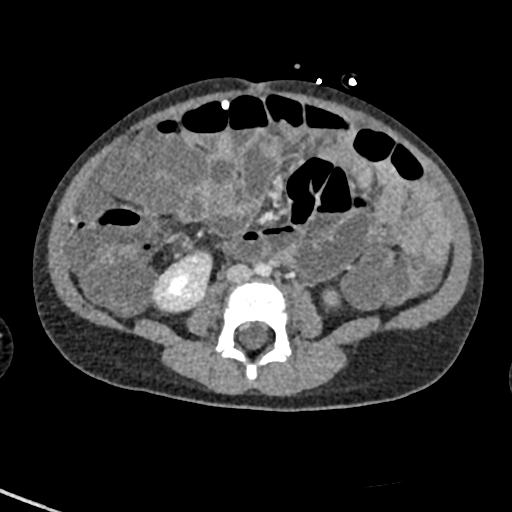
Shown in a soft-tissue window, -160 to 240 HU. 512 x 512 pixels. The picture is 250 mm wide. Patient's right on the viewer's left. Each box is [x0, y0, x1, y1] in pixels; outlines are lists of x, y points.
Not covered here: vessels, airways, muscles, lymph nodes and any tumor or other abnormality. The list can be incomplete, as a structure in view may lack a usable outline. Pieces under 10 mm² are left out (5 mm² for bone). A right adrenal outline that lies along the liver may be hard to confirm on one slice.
Transverse CT slice, male, 3 years old, contrast given.
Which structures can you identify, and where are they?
| Label | Position |
|---|---|
| Small intestine | [148, 215, 166, 229]; outline 245,93 294,96 338,112 356,125 383,130 407,146 430,174 451,224 445,266 408,253 396,244 372,242 337,274 313,281 279,259 265,262 234,259 223,250 224,240 207,222 178,219 175,215 190,190 208,177 209,155 217,149 218,141 229,126 231,99; [177, 240, 194, 252]; 81.1 cm² |
| Large intestine | outline 218,98 228,103 228,120 215,149 207,155 205,178 189,189 175,211 145,213 158,243 149,263 156,274 150,289 150,303 127,318 93,303 60,253 70,220 87,185 119,145 164,118; outline 374,245 387,246 435,264 441,269 441,281 435,288 411,297 398,306 383,306 372,310 353,306 342,292 342,280 364,251; 54.0 cm² |
| Right kidney | outline 197,251 205,252 211,258 207,285 200,300 193,306 181,311 170,312 159,308 152,297 152,289 159,277 173,264; 6.1 cm² |
| Left kidney | [323, 289, 341, 307] |
| Bones | outline 250,283 274,286 282,296 285,333 290,350 282,361 266,363 261,361 273,349 276,334 269,324 260,320 244,321 233,332 233,345 243,355 243,359 226,357 217,348 224,327 224,315 232,293 238,287; [247, 365, 255, 378] |
| Skin surface | [1, 324, 11, 371]; outline 210,78 237,78 251,82 295,80 338,90 396,120 426,144 453,173 469,201 479,229 483,249 483,288 475,320 459,354 436,381 404,397 360,407 321,411 232,409 181,401 101,381 75,367 50,340 34,299 32,258 40,221 58,183 74,161 121,118 165,92 |